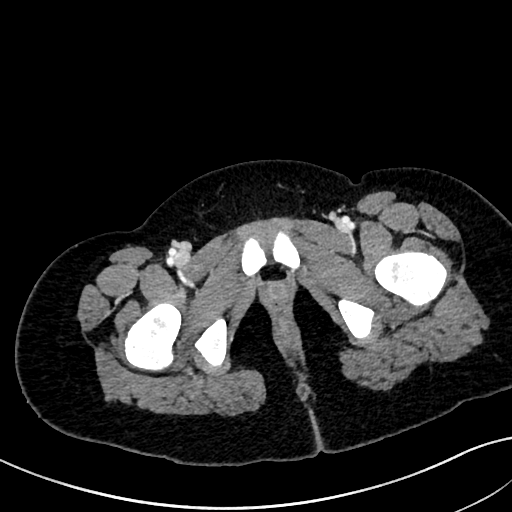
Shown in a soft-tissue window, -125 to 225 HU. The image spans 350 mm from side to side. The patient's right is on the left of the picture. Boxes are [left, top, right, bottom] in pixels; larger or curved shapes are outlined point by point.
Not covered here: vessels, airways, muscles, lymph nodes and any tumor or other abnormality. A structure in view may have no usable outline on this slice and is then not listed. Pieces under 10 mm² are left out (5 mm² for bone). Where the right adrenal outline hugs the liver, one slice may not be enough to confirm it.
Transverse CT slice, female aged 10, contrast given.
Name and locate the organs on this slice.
[{"structure": "right proximal femur", "location": ["outline 162,303 168,303 175,307 181,316 179,330 171,348 172,362 158,370 133,365 128,361 125,354 125,341 128,330 150,309"]},
{"structure": "left proximal femur", "location": ["outline 410,252 426,253 433,256 441,263 446,272 446,277 437,295 421,305 413,305 403,297 385,288 375,276 376,265 383,258 393,254"]},
{"structure": "other bones", "location": ["outline 219,319 222,319 226,325 226,351 221,363 218,365 213,365 202,355 195,344 203,333", "outline 250,238 254,239 257,242 263,251 266,261 257,271 251,275 248,275 244,272 242,268 242,254 245,244", "outline 279,233 284,234 289,239 297,252 299,257 299,265 295,268 292,268 280,261 277,261 274,258 274,242", "outline 343,299 366,307 373,312 370,330 366,336 361,338 356,337 350,331 338,306 338,303"]},
{"structure": "skin surface", "location": ["outline 271,159 308,162 350,178 384,168 435,170 466,183 510,219 511,388 470,401 421,427 362,449 324,453 300,461 264,461 234,468 187,467 129,453 76,439 41,419 20,387 14,346 24,305 49,264 78,242 136,227 168,197 199,176 241,162"]}]